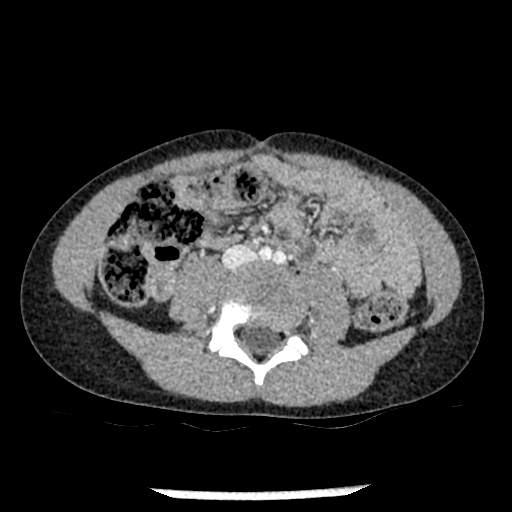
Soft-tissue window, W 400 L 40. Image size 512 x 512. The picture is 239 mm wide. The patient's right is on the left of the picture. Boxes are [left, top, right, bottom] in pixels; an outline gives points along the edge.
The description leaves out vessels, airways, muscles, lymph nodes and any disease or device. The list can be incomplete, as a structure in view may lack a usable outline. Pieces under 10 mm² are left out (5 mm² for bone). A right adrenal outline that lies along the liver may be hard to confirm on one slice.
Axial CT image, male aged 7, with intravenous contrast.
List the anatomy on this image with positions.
Large bowel: outline 162,176 170,177 175,185 175,204 179,208 198,211 205,227 200,238 191,245 181,244 174,238 158,243 146,242 143,250 149,264 147,299 137,305 123,305 114,301 100,282 98,266 104,236 134,192; outline 237,165 254,167 267,173 275,185 272,194 267,199 257,203 237,205 233,204 226,197 198,198 189,193 188,185 196,176; outline 377,290 387,290 404,299 407,302 407,314 399,325 391,329 380,332 361,331 355,324 357,306 366,297; area 25.2 cm²
Small bowel: outline 177,175 191,175 185,187 190,197 224,199 239,210 238,213 229,216 230,222 216,231 218,236 235,233 243,236 226,249 200,246 190,250 181,262 171,296 163,301 155,302 148,290 151,266 145,251 146,245 158,245 171,239 181,247 193,246 207,230 206,220 198,209 177,204 179,192 174,179; outline 259,154 306,170 369,182 376,193 402,216 411,233 421,265 421,281 416,292 406,298 397,291 377,287 361,297 351,298 344,276 337,267 321,263 301,266 292,253 275,248 271,241 276,231 269,212 280,200 297,199 295,208 302,219 301,230 311,238 341,239 348,228 337,217 333,217 327,227 320,227 317,223 326,197 303,194 284,185 251,161; area 35.1 cm²
Bone: outline 231,301 249,308 249,315 246,320 235,324 232,328 232,333 238,347 255,364 261,365 266,363 276,353 281,351 287,344 287,341 293,336 301,340 307,348 307,352 301,354 296,360 283,361 276,364 265,373 262,383 257,384 254,380 254,372 250,367 235,358 221,356 218,350 212,351 209,347 212,339 212,330 220,320 222,308
Body surface (skin): outline 211,129 239,130 258,136 308,132 338,140 408,175 448,209 471,244 483,288 483,322 479,340 466,365 449,383 431,395 402,407 350,417 291,419 202,415 101,397 69,382 44,361 26,331 20,294 28,256 46,223 76,191 112,166 174,138